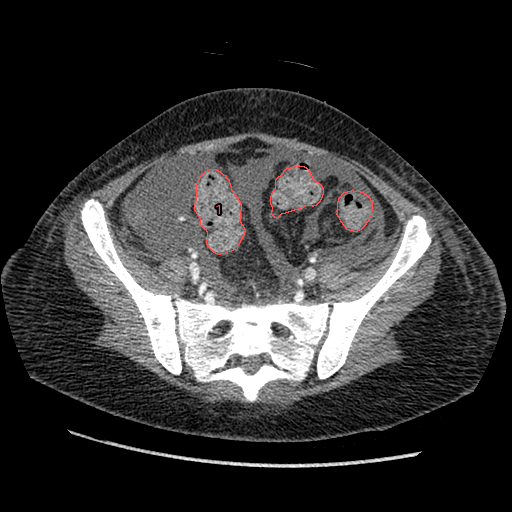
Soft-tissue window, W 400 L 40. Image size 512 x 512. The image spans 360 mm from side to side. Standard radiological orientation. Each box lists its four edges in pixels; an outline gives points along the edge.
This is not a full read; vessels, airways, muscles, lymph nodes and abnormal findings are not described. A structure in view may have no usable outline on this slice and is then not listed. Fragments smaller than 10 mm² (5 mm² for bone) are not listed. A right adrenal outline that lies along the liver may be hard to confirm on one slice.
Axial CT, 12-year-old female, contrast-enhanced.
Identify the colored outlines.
1: large intestine
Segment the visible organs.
The large intestine is at outline (209, 169) (220, 171) (229, 180) (231, 189) (241, 204) (240, 221) (245, 229) (237, 249) (220, 254) (213, 252) (207, 246) (207, 232) (200, 225) (200, 219) (194, 210) (196, 183) (199, 177); outline (298, 165) (306, 167) (312, 177) (322, 186) (322, 197) (316, 205) (306, 205) (282, 213) (278, 217) (274, 217) (271, 214) (272, 207) (270, 204) (270, 196) (275, 188) (275, 179) (286, 168); outline (351, 190) (363, 192) (370, 198) (372, 202) (372, 211) (368, 221) (361, 229) (357, 231) (346, 229) (336, 214) (338, 198) (343, 192). The bones are at outline (89, 200) (101, 206) (117, 256) (134, 281) (154, 295) (169, 296) (175, 310) (178, 309) (176, 302) (181, 300) (198, 305) (207, 303) (228, 311) (250, 306) (260, 308) (290, 303) (316, 306) (326, 303) (325, 328) (312, 347) (312, 357) (301, 378) (283, 377) (267, 381) (252, 400) (244, 395) (240, 385) (229, 379) (198, 378) (186, 361) (188, 342) (180, 336) (178, 311) (174, 312) (173, 319) (181, 370) (176, 374) (167, 369) (153, 352) (144, 318) (130, 292) (90, 241) (81, 213) with a hole (226, 317) (234, 322) (233, 328) (215, 340) (210, 339) (208, 328) with a hole (277, 322) (294, 332) (298, 340) (292, 345) (282, 343) (271, 331) with a hole (243, 350) (267, 353) (273, 358) (273, 363) (259, 367) (251, 377) (240, 366) (233, 372) (226, 371) (224, 363) (231, 355) (238, 355); outline (414, 216) (420, 216) (425, 221) (425, 229) (430, 239) (428, 246) (368, 310) (356, 330) (343, 364) (327, 377) (320, 378) (317, 370) (318, 356) (329, 333) (330, 316) (334, 304) (359, 299) (382, 278) (401, 245) (408, 222). The skin surface is at outline (232, 88) (288, 90) (337, 108) (408, 162) (471, 231) (495, 266) (505, 308) (487, 363) (477, 383) (466, 395) (383, 431) (323, 441) (246, 442) (183, 435) (134, 423) (68, 397) (38, 382) (30, 374) (16, 344) (1, 295) (2, 266) (26, 240) (64, 187) (95, 159) (168, 108) (201, 94).